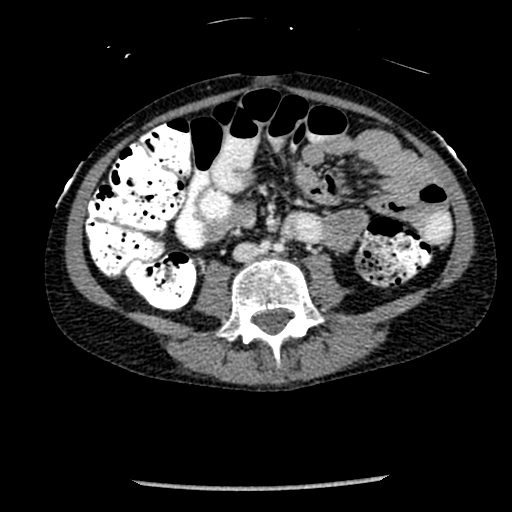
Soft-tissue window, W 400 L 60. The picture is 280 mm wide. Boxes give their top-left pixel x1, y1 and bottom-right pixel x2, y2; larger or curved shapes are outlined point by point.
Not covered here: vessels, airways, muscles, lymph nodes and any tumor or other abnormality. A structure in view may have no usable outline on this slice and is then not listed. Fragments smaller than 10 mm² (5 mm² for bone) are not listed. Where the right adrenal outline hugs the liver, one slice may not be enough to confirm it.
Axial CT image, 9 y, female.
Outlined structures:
- Small intestine: outline [259, 87, 300, 95, 311, 105, 339, 108, 347, 115, 346, 133, 350, 137, 367, 128, 382, 128, 404, 147, 426, 159, 447, 191, 452, 219, 451, 237, 443, 243, 434, 244, 407, 220, 370, 207, 365, 200, 381, 194, 383, 190, 366, 180, 379, 179, 383, 175, 373, 163, 352, 151, 327, 154, 322, 163, 312, 167, 320, 179, 329, 172, 339, 181, 342, 186, 339, 201, 322, 204, 311, 200, 297, 187, 292, 173, 293, 164, 301, 158, 301, 148, 308, 139, 305, 137, 294, 153, 289, 138, 280, 151, 274, 152, 262, 126, 252, 163, 255, 177, 251, 184, 231, 194, 239, 200, 255, 203, 255, 223, 249, 228, 237, 225, 218, 241, 209, 242, 199, 249, 185, 247, 176, 235, 175, 226, 193, 174, 192, 119, 205, 115, 220, 102, 231, 101]; outline [294, 209, 303, 210, 317, 216, 326, 216, 341, 210, 356, 209, 364, 211, 367, 214, 367, 219, 355, 239, 351, 251, 343, 253, 316, 243, 298, 241, 283, 236, 280, 232, 281, 224, 287, 214]
- Large intestine: outline [179, 117, 186, 117, 190, 122, 191, 170, 184, 198, 165, 228, 143, 232, 163, 245, 164, 254, 173, 250, 185, 252, 195, 269, 195, 281, 187, 302, 168, 309, 151, 305, 125, 276, 110, 277, 103, 273, 90, 253, 85, 226, 92, 195, 107, 178, 121, 150, 155, 126]; outline [377, 216, 389, 216, 405, 221, 433, 248, 433, 255, 428, 264, 398, 286, 375, 285, 366, 280, 354, 264, 364, 228]
- Skeleton: outline [274, 259, 298, 268, 310, 301, 323, 320, 311, 325, 302, 336, 285, 337, 279, 345, 278, 361, 273, 348, 260, 337, 244, 343, 239, 333, 233, 339, 219, 335, 232, 311, 232, 290, 238, 273, 249, 264] with a hole [278, 307, 288, 308, 295, 313, 295, 317, 278, 334, 269, 335, 250, 321, 254, 313]
- Outer skin contour: outline [288, 72, 326, 76, 369, 90, 411, 114, 452, 148, 481, 199, 495, 244, 495, 289, 478, 325, 462, 338, 404, 363, 299, 389, 268, 392, 221, 389, 146, 377, 100, 359, 75, 344, 59, 328, 50, 310, 44, 259, 56, 204, 79, 164, 122, 121, 178, 88, 226, 74, 270, 76]